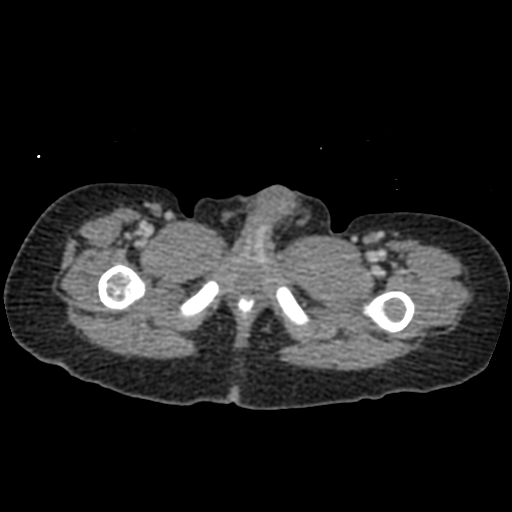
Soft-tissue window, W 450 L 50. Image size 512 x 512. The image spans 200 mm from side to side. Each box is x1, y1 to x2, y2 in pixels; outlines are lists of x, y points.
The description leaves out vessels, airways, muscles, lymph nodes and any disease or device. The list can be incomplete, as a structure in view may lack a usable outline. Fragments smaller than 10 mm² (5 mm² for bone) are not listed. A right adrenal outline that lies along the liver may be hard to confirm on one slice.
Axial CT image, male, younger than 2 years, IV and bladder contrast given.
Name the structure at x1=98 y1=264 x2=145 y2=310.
Right proximal femur.
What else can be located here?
Rectum: x1=233 y1=294 x2=257 y2=319
Left proximal femur: x1=363 y1=290 x2=414 y2=332
Other bones: outline [210, 281, 215, 282, 218, 286, 218, 292, 213, 297, 212, 300, 199, 312, 188, 316, 184, 315, 181, 309, 183, 304, 194, 296]; x1=276 y1=286 x2=307 y2=324
Outer skin contour: outline [102, 183, 151, 185, 187, 203, 282, 187, 313, 197, 342, 222, 376, 213, 425, 213, 447, 217, 483, 235, 508, 264, 510, 284, 507, 301, 510, 305, 484, 365, 473, 376, 432, 391, 400, 392, 348, 403, 279, 409, 209, 402, 170, 404, 130, 396, 84, 380, 34, 356, 21, 345, 1, 307, 1, 302, 4, 302, 1, 282, 41, 214, 69, 192]